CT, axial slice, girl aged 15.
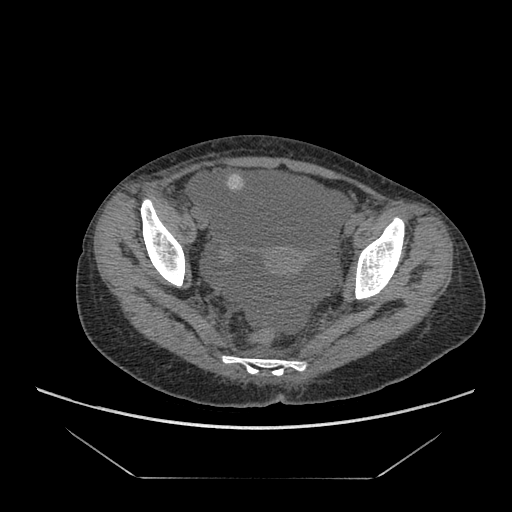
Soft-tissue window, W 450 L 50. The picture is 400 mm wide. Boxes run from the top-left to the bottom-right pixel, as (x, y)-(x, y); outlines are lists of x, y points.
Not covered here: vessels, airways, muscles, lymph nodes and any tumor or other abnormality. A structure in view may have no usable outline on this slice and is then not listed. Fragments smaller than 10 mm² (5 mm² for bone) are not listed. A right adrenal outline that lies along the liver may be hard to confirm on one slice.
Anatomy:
[{"structure": "small intestine", "location": ["outline (231, 174) (240, 174) (244, 177) (244, 185) (240, 191) (232, 191) (227, 187) (226, 180)"], "area": "about 1.8 cm² on this slice"},
{"structure": "rectum", "location": ["outline (268, 325) (272, 326) (275, 329) (273, 339) (269, 344) (260, 345) (253, 343) (246, 336) (247, 332) (251, 332) (257, 328)"], "area": "about 2.7 cm² on this slice"},
{"structure": "uterus and cervix", "location": ["outline (271, 246) (292, 246) (299, 248) (306, 253) (307, 262) (302, 268) (294, 273) (289, 275) (276, 275) (266, 268) (261, 255) (262, 251) (265, 248)"], "area": "about 6.9 cm² on this slice"},
{"structure": "gonads (ovaries)", "location": ["outline (223, 244) (239, 244) (252, 247) (260, 247) (261, 249) (260, 251) (240, 251) (233, 261) (229, 263) (223, 263) (219, 260) (218, 257) (218, 249)", "outline (308, 249) (328, 249) (329, 251) (326, 254) (314, 260) (311, 260) (306, 251)"], "area": "about 4.2 cm² on this slice"},
{"structure": "skeleton", "location": ["outline (145, 200) (151, 202) (158, 218) (182, 249) (185, 270) (180, 285) (168, 281) (156, 269) (150, 259) (142, 232) (141, 207)", "outline (225, 356) (248, 360) (257, 359) (280, 360) (290, 363) (296, 362) (299, 366) (302, 365) (304, 367) (302, 369) (297, 369) (291, 365) (284, 365) (281, 363) (276, 365) (271, 365) (268, 363) (259, 365) (252, 361) (247, 361) (245, 363) (241, 361) (226, 362) (223, 359)", "(247, 366)-(256, 373)", "(273, 369)-(283, 375)", "outline (395, 218) (400, 219) (403, 223) (403, 241) (397, 265) (387, 283) (377, 293) (368, 297) (358, 298) (355, 288) (357, 264) (360, 254) (383, 233)"]},
{"structure": "outer skin contour", "location": ["outline (249, 134) (289, 138) (325, 148) (433, 203) (463, 236) (481, 280) (484, 309) (475, 331) (442, 357) (398, 383) (351, 399) (308, 405) (280, 403) (240, 408) (193, 403) (143, 383) (107, 359) (86, 335) (76, 302) (78, 261) (84, 236) (96, 211) (123, 179) (145, 164) (200, 142)"]}]